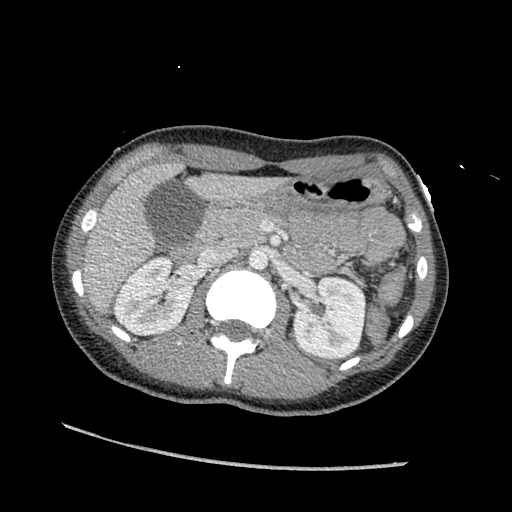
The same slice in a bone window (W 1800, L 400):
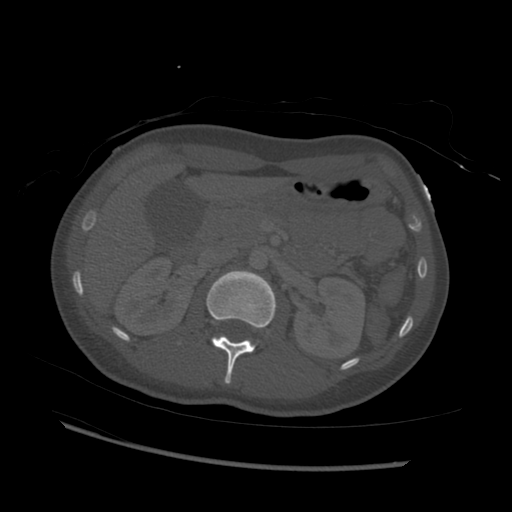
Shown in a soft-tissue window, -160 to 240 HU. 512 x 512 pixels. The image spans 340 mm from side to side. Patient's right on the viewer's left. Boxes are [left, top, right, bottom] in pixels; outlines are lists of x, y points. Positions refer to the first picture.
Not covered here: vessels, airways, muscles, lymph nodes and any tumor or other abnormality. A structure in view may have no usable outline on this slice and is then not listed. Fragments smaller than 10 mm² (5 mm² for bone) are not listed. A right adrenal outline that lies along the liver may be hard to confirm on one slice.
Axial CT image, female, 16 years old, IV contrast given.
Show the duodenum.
Outline 213,203 220,204 227,209 222,215 220,235 215,240 199,250 191,263 182,263 173,260 170,256 172,250 191,244 199,237 208,217 210,205.
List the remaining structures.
Vertebral canal: [220, 319, 250, 340]
Liver: outline 158,163 184,164 185,168 155,183 145,194 143,211 154,249 121,282 106,314 100,316 90,303 83,285 86,241 114,189 133,172; [185, 171, 292, 201]
Gallbladder: outline 167,180 182,182 205,205 203,219 194,238 189,243 172,249 164,249 157,243 145,212 145,199 148,193 155,186
Stomach: outline 357,175 366,175 380,180 388,188 389,196 379,203 350,209 278,208 268,203 267,197 272,192 299,178 317,179
Pancreas: [223, 207, 280, 247]
Small bowel: outline 377,207 383,207 396,216 406,233 402,247 381,263 371,265 357,254 327,273 307,274 297,269 285,256 284,247 291,239 286,218 290,210 343,212
Large bowel: outline 401,265 405,267 403,293 399,302 395,306 385,307 389,318 386,338 380,347 374,348 365,333 366,311 370,302 378,293 382,277
Right kidney: outline 160,256 168,258 190,281 193,292 180,321 173,328 147,335 132,333 115,317 115,299 123,284 137,269
Left kidney: outline 325,277 349,280 358,286 364,295 363,326 358,346 355,351 334,359 307,352 297,343 293,332 293,318 299,306 305,306 319,316 324,314 325,303 317,287 320,280
Bone: [72, 271, 83, 295]; [82, 210, 95, 230]; [112, 326, 129, 341]; outline 241,270 247,270 261,276 274,293 276,302 274,316 262,328 255,328 237,318 216,320 206,305 207,293 212,284 227,272; outline 221,335 224,335 230,341 233,342 240,342 245,339 248,339 253,344 255,344 254,350 252,352 243,353 235,359 231,374 231,380 228,384 224,381 227,369 227,354 224,350 217,348 211,341 211,339 214,336 219,337; [340, 357, 359, 370]; [398, 316, 413, 337]; [408, 215, 421, 231]; [417, 257, 427, 278]
Body surface (skin): outline 185,124 223,126 276,138 366,136 390,145 408,162 429,194 445,249 449,281 445,304 431,340 419,358 397,380 360,403 330,413 279,417 224,403 177,403 152,397 112,379 82,351 62,319 52,285 52,249 64,213 85,182 120,145 156,128